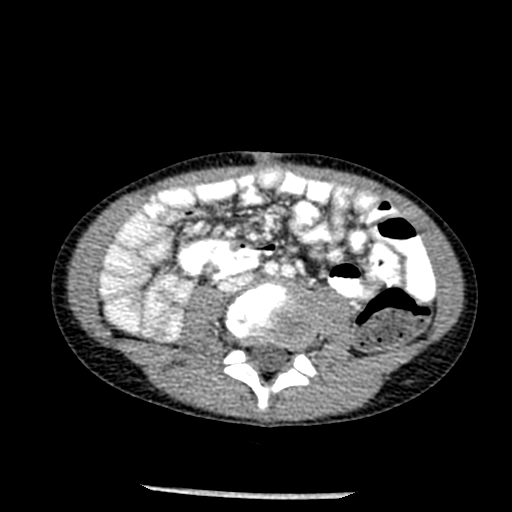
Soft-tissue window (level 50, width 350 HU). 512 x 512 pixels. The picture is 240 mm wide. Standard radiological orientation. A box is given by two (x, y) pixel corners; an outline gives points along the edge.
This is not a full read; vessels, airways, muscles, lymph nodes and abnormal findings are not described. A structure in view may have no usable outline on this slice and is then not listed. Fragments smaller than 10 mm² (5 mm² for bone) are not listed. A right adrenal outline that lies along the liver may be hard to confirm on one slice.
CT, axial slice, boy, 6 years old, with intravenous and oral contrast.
Anatomy:
| Structure | Location |
|---|---|
| Small intestine | outline (267, 166) (277, 166) (306, 178) (376, 191) (380, 196) (363, 210) (352, 207) (340, 209) (304, 195) (276, 195) (270, 191) (261, 193) (265, 198) (263, 203) (245, 205) (233, 199) (207, 205) (205, 216) (172, 225) (169, 255) (151, 271) (152, 278) (170, 272) (195, 281) (185, 305) (179, 340) (170, 344) (155, 342) (106, 321) (98, 291) (102, 262) (117, 232) (151, 194) (164, 188) (218, 182) |
| Large intestine | outline (206, 235) (242, 238) (248, 240) (252, 245) (274, 241) (277, 244) (277, 249) (271, 257) (262, 256) (258, 267) (236, 273) (212, 284) (201, 276) (192, 276) (186, 273) (176, 259) (178, 248) (184, 242); outline (296, 200) (307, 200) (312, 202) (323, 211) (328, 218) (331, 227) (332, 238) (330, 242) (324, 244) (307, 244) (300, 243) (292, 237) (288, 229) (288, 219) (292, 211) (293, 204); outline (381, 200) (391, 200) (402, 210) (421, 237) (435, 277) (435, 300) (425, 304) (434, 309) (427, 327) (411, 339) (391, 347) (362, 352) (352, 343) (351, 327) (359, 310) (374, 295) (357, 300) (343, 297) (327, 283) (325, 269) (353, 255) (350, 233) |
| Bones | outline (237, 350) (243, 352) (245, 359) (242, 362) (249, 365) (256, 372) (260, 385) (268, 389) (272, 387) (281, 374) (294, 367) (294, 360) (301, 354) (309, 361) (315, 370) (315, 373) (312, 376) (305, 373) (303, 374) (308, 380) (305, 385) (290, 385) (275, 392) (270, 389) (268, 391) (267, 405) (264, 408) (261, 408) (258, 405) (258, 396) (254, 390) (245, 382) (232, 377) (224, 371) (229, 365) (228, 363) (225, 363) (224, 360) (229, 354); outline (266, 283) (280, 285) (285, 288) (286, 299) (280, 306) (271, 310) (267, 318) (269, 321) (268, 326) (266, 324) (257, 327) (254, 325) (249, 329) (248, 334) (241, 337) (235, 335) (226, 324) (229, 307) (251, 290) |
| Skin surface | outline (242, 150) (315, 153) (359, 164) (411, 191) (448, 224) (465, 248) (475, 271) (477, 312) (463, 352) (437, 383) (393, 409) (363, 419) (321, 426) (266, 428) (201, 419) (148, 403) (104, 382) (77, 358) (58, 327) (51, 302) (54, 263) (73, 226) (106, 196) (147, 174) (196, 156) |